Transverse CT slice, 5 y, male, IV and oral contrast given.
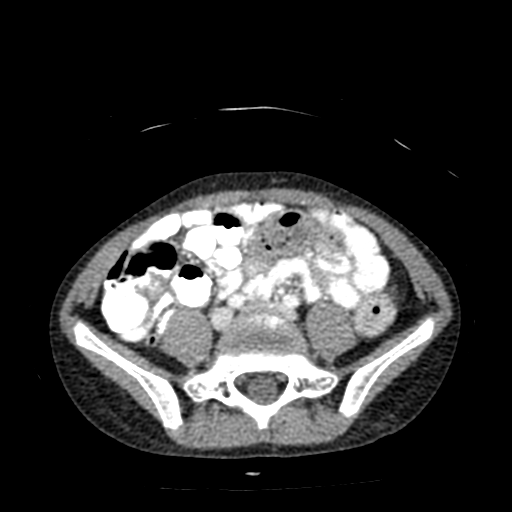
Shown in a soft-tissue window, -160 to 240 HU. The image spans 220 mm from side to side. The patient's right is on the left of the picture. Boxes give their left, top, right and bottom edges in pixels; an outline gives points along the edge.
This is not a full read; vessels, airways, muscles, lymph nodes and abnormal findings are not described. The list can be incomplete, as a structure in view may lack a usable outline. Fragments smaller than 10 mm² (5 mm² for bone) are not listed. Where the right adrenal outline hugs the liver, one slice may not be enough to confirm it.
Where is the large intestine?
Outline (152, 240) (172, 242) (179, 251) (179, 261) (168, 285) (174, 302) (160, 314) (142, 341) (123, 342) (110, 330) (102, 313) (100, 302) (103, 279) (121, 250) (127, 248) (135, 251); outline (289, 208) (306, 212) (317, 220) (338, 228) (343, 234) (345, 250) (341, 252) (313, 250) (284, 256) (263, 273) (248, 277) (243, 270) (243, 263) (252, 231) (270, 214); left=355, top=293, right=397, bottom=339.
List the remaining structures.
Small intestine: outline (253, 200) (272, 200) (286, 206) (266, 214) (249, 232) (241, 261) (241, 271) (247, 279) (254, 280) (265, 274) (284, 258) (347, 251) (343, 230) (307, 209) (319, 206) (341, 209) (371, 232) (389, 265) (386, 287) (365, 294) (354, 309) (348, 310) (326, 299) (306, 304) (302, 282) (298, 276) (293, 276) (267, 300) (257, 300) (235, 291) (217, 304) (208, 302) (200, 308) (181, 307) (170, 316) (158, 343) (148, 347) (148, 336) (164, 313) (177, 303) (171, 285) (182, 252) (177, 242) (170, 238) (151, 238) (135, 249) (130, 247) (131, 242) (168, 214) (210, 210)
Bones: outline (78, 323) (83, 324) (100, 341) (123, 358) (167, 381) (177, 399) (181, 419) (181, 423) (175, 429) (164, 425) (156, 405) (135, 377) (110, 359) (77, 343) (74, 328); outline (250, 353) (301, 355) (316, 368) (334, 375) (337, 380) (327, 392) (313, 397) (303, 395) (285, 403) (268, 418) (266, 426) (262, 428) (239, 405) (228, 405) (214, 397) (196, 401) (184, 388) (188, 380) (209, 371) (219, 356) with a hole (256, 369) (281, 371) (288, 377) (284, 393) (273, 404) (258, 405) (233, 386) (233, 379) (238, 374); outline (428, 319) (433, 322) (430, 336) (390, 362) (369, 387) (358, 409) (349, 416) (345, 415) (340, 410) (340, 406) (346, 388) (357, 370) (401, 343)
Skin surface: outline (258, 171) (298, 172) (340, 186) (395, 218) (435, 254) (453, 280) (461, 310) (457, 348) (441, 385) (426, 407) (403, 428) (372, 443) (344, 451) (246, 460) (201, 459) (148, 453) (116, 441) (84, 418) (70, 400) (56, 372) (49, 343) (49, 317) (60, 283) (78, 259) (108, 232) (175, 188) (208, 175)